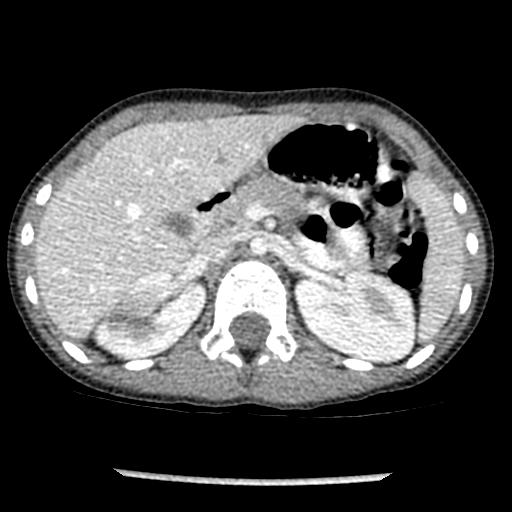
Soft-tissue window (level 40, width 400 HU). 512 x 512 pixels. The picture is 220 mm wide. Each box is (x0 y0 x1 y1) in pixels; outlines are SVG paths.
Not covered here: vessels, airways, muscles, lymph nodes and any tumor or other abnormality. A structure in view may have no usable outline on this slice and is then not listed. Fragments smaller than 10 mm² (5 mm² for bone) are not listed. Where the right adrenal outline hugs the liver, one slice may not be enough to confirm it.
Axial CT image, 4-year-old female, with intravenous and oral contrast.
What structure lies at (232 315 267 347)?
Vertebral canal.
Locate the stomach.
Outline M336 120L358 122L368 127L379 141L383 156L381 171L369 187L349 195L318 194L290 185L264 168L265 153L281 138L308 122Z.
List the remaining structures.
Liver: outline M252 115L302 116L304 119L273 140L235 179L164 216L162 226L170 233L186 238L189 243L186 258L178 268L144 271L120 292L83 339L77 340L65 334L46 310L35 269L38 230L57 190L103 144L126 130L165 121Z
Right kidney: outline M152 272H162L199 284L205 291L204 303L194 321L168 348L147 357L126 360L102 346L95 339L94 332L127 288L139 277Z
Gallbladder: (167 214 191 233)
Duodenum: outline M224 188H229L233 190V196L227 202L208 213L200 214L194 211L193 205L198 200Z
Pancreas: outline M257 179H268L296 192L300 197V212L298 216L286 223L280 224L275 214L268 206L261 201L250 200L242 207V222L231 217L227 210L236 199L239 191L247 183Z
Small bowel: outline M303 191L316 196H355L358 199L370 269L345 274L332 273L315 267L305 259L291 237L292 227L301 217Z
Left kidney: outline M353 274H378L408 293L414 339L401 356L386 361H370L350 355L318 336L304 319L295 294L301 280L331 287Z
Large bowel: outline M392 144L413 163L404 184L425 228L426 253L420 283L416 288L407 287L379 268L371 254L365 232L361 196L378 183L384 169L387 148Z
Spleen: outline M414 171L426 175L447 198L455 214L463 245V274L457 298L442 327L428 339L420 338L419 322L430 237L421 208L406 185L408 174Z
Bone: (21 224 33 244); (26 277 37 303); (35 184 51 204); (63 341 90 362); (126 359 152 370); outline M250 260H258L270 267L285 291V323L296 344L287 361L280 359L266 344L272 327L269 320L261 313L248 309L234 316L229 323L228 331L233 345L224 351L238 357L240 366L223 357L221 352L210 359L201 347V341L214 326L215 304L221 281L237 264Z; (258 354 266 363); (344 358 369 370); (407 345 433 367); (453 193 466 213); (459 284 471 312); (466 233 478 253)
Body surface (skin): outline M312 87L361 90L399 106L435 138L476 192L491 231L493 275L481 317L456 354L436 373L414 386L310 410L249 405L203 407L137 401L86 387L58 369L34 342L16 309L3 258L19 198L44 163L97 114L141 92L163 88L259 91Z